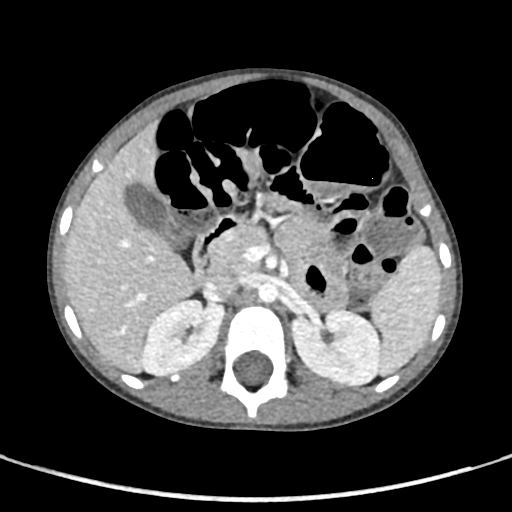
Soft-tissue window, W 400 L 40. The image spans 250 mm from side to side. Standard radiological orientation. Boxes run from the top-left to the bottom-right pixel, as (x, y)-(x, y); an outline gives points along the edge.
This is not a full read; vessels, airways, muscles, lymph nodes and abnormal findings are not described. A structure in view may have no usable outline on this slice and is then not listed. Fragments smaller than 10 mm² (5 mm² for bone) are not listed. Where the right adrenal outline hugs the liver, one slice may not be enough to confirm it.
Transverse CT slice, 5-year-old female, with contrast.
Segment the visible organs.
- Liver: outline (156, 119) (152, 132) (155, 150) (151, 168) (153, 185) (130, 177) (122, 185) (119, 199) (123, 210) (137, 227) (162, 238) (178, 254) (191, 274) (193, 290) (153, 318) (143, 339) (140, 370) (133, 373) (107, 360) (84, 331) (68, 292) (65, 255) (72, 222) (89, 187) (123, 146)
- Gallbladder: outline (130, 180) (139, 180) (145, 183) (164, 199) (169, 211) (168, 227) (179, 240) (178, 245) (173, 244) (157, 233) (140, 227) (129, 216) (124, 208) (121, 196) (124, 185)
- Right kidney: outline (187, 300) (197, 301) (202, 307) (209, 304) (222, 306) (224, 311) (213, 345) (198, 360) (173, 373) (154, 374) (147, 371) (143, 366) (143, 352) (152, 323) (166, 309)
- Large intestine: outline (268, 78) (305, 82) (323, 100) (346, 100) (368, 116) (379, 130) (391, 156) (392, 168) (388, 178) (369, 192) (358, 190) (324, 196) (312, 191) (296, 164) (291, 163) (282, 171) (260, 180) (247, 204) (222, 214) (182, 248) (181, 239) (170, 226) (170, 206) (157, 191) (154, 180) (157, 156) (154, 132) (161, 116) (172, 108) (187, 109) (199, 98) (227, 86); (347, 242)-(397, 311)
- Duodenum: outline (226, 215) (236, 216) (241, 220) (241, 222) (235, 228) (222, 235) (212, 244) (211, 256) (213, 260) (213, 269) (206, 281) (199, 286) (195, 282) (195, 269) (192, 260) (194, 245) (200, 236) (210, 230) (220, 218)
- Pancreas: (213, 225)-(266, 272)
- Spinal canal: (236, 352)-(270, 384)
- Small intestine: outline (292, 165) (307, 189) (328, 207) (357, 192) (365, 194) (375, 207) (387, 186) (404, 186) (410, 193) (410, 211) (425, 230) (424, 241) (403, 254) (380, 256) (359, 240) (347, 261) (346, 306) (325, 312) (316, 309) (290, 284) (286, 259) (273, 239) (274, 231) (293, 212) (269, 213) (264, 203) (268, 181)
- Left kidney: outline (336, 309) (365, 318) (379, 338) (377, 371) (374, 377) (364, 384) (349, 385) (318, 375) (306, 365) (296, 349) (291, 332) (292, 321) (298, 317) (308, 319) (316, 326) (321, 339) (329, 344) (334, 336) (327, 329) (325, 318) (329, 311)
- Spleen: outline (419, 246) (427, 246) (433, 251) (439, 268) (440, 283) (435, 313) (425, 338) (414, 354) (399, 368) (382, 376) (379, 374) (382, 336) (372, 319) (372, 305) (378, 293) (395, 275) (403, 259)
- Skeleton: (60, 207)-(72, 234); (65, 306)-(80, 337); (93, 160)-(102, 171); (122, 375)-(143, 388); (171, 374)-(178, 380); outline (252, 306) (268, 309) (280, 323) (285, 359) (283, 378) (286, 383) (285, 394) (259, 404) (252, 417) (248, 414) (247, 407) (238, 398) (221, 388) (226, 370) (225, 348) (228, 344) (230, 325) (241, 310) with a hole (250, 349) (258, 349) (265, 353) (271, 359) (274, 368) (269, 382) (254, 394) (246, 391) (236, 381) (231, 370) (232, 361); (376, 375)-(398, 391); (420, 205)-(430, 215); (432, 315)-(444, 340); (439, 244)-(450, 267)
- Outer skin contour: outline (241, 70) (320, 75) (376, 100) (406, 130) (453, 228) (461, 260) (462, 292) (459, 316) (451, 339) (434, 367) (410, 392) (368, 417) (309, 431) (230, 430) (172, 421) (126, 401) (98, 382) (73, 354) (56, 322) (47, 285) (48, 238) (57, 204) (78, 165) (114, 124) (153, 94) (201, 76)